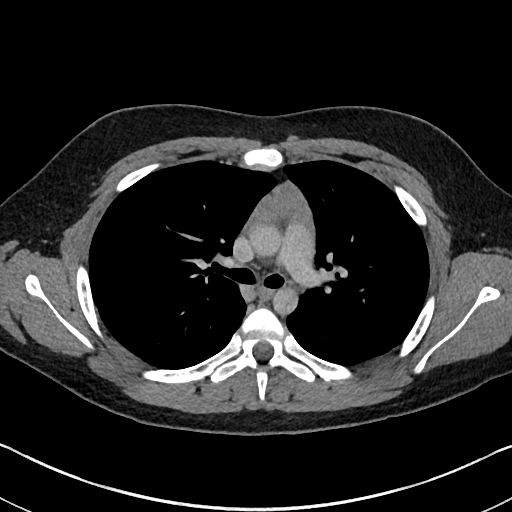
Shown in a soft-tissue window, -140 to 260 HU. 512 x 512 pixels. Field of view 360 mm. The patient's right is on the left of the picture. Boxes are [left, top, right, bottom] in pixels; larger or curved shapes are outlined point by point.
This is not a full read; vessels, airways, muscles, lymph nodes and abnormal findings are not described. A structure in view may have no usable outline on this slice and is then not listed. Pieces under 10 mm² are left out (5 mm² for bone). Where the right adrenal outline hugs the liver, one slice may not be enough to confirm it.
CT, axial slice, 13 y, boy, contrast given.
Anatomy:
Spinal canal at [253, 341, 272, 359]. The right lung is at outline 194,162 216,162 263,172 273,179 273,186 247,216 233,240 230,254 217,251 209,260 202,257 179,258 180,262 190,262 198,268 188,277 202,276 206,285 210,274 205,272 215,262 228,270 244,268 253,275 253,281 235,282 245,304 245,312 225,346 198,363 170,369 145,361 123,345 106,326 92,294 90,247 106,211 125,190 149,174 with a hole 177,231 201,237 204,241 194,242 180,236; 128.2 cm². Left lung at outline 306,162 336,162 380,182 415,223 427,252 427,288 410,329 390,349 354,363 335,363 311,353 288,328 288,317 296,310 302,296 315,288 330,294 340,279 348,277 348,270 334,262 332,251 325,255 328,267 316,262 318,234 314,212 303,191 285,171 286,166; 96.0 cm². The thymus is at outline 287,180 298,189 309,207 313,233 311,234 308,231 303,222 297,219 291,219 281,228 270,225 256,225 252,227 246,235 242,235 240,233 242,229 259,202 276,186; 10.3 cm². Esophagus: outline 257,281 261,282 261,284 265,288 275,290 274,296 271,300 262,300 259,297 256,289 257,287 255,286; 1.2 cm². Bones: outline 29,275 33,275 37,278 43,294 53,308 64,320 88,340 91,345 90,347 81,341 61,322 54,311 43,299 31,294 26,289 25,281; outline 80,268 82,268 87,274 91,299 99,331 98,334 86,319 78,299 76,278 78,270; outline 154,164 156,164 157,166 127,187 121,190 117,188 120,181 127,175 136,170; outline 234,335 239,336 242,342 250,339 257,340 251,349 251,354 255,360 255,367 246,365 216,382 211,379 210,373 198,379 173,383 149,379 144,375 150,371 182,370 195,366 221,352 230,343 with a hole 240,346 243,348 244,352 237,359 222,365 215,371 213,370 217,365 237,353; [242, 308, 283, 336]; [244, 149, 281, 166]; [257, 372, 267, 398]; outline 289,335 292,336 303,350 316,358 345,368 349,375 345,378 330,379 327,381 312,368 309,368 308,369 313,374 314,378 312,381 307,381 282,365 271,365 270,360 274,355 274,347 266,339 267,337 275,339 281,343 282,353 288,359 298,364 302,365 304,363 286,349 284,340; outline 396,188 402,189 417,202 425,216 425,223 418,223 410,215 402,204 396,192; outline 430,299 433,299 433,311 429,323 415,346 406,354 402,355 401,352 404,341 414,326 420,313; outline 487,286 496,289 499,292 499,295 495,299 482,302 478,305 472,311 463,325 453,335 436,347 427,357 423,367 419,371 417,371 416,367 422,358 463,320 476,302 481,290. Skin surface: outline 150,104 190,104 261,116 332,106 370,106 410,114 442,130 493,182 511,194 511,372 437,405 371,423 293,435 230,435 159,427 118,415 2,353 0,203 98,118 123,108.